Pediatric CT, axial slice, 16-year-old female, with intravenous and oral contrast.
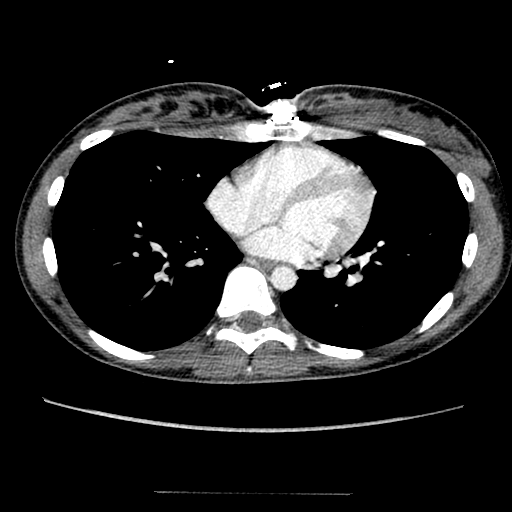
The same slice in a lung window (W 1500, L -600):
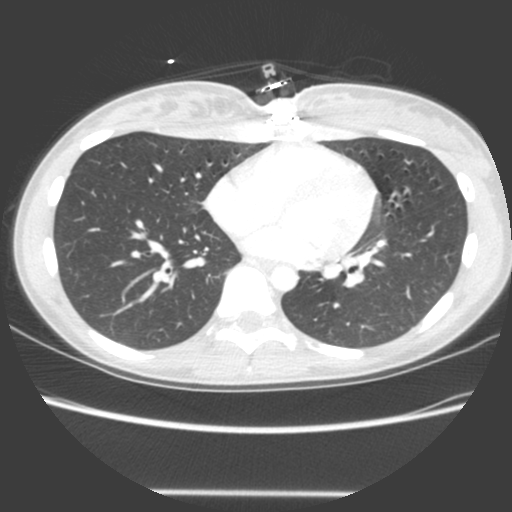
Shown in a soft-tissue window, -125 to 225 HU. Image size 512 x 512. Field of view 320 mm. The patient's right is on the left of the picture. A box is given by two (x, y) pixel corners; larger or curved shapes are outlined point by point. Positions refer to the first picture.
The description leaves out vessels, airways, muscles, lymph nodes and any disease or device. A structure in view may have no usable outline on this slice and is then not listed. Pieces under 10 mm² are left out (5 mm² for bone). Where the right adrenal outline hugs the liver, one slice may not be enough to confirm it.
On this slice:
[{"structure": "right lung", "location": ["outline (130, 132) (264, 145) (222, 175) (200, 203) (241, 256) (224, 273) (221, 294) (211, 316) (190, 337) (158, 349) (137, 349) (91, 327) (74, 308) (62, 286) (54, 245) (54, 213) (76, 161) (92, 147) with a hole (133, 231) (144, 232) (146, 237) (141, 240) (133, 238) with a hole (148, 239) (164, 246) (170, 254) (171, 271) (176, 276) (170, 288) (165, 282) (160, 282) (149, 296) (139, 302) (153, 282) (153, 272) (164, 261) (156, 252) (149, 250) with a hole (205, 247) (208, 250) (202, 266) (183, 267) (185, 261) (202, 254)"], "area": "119.1 cm²"},
{"structure": "right breast", "location": ["outline (188, 82) (233, 88) (249, 100) (253, 112) (243, 120) (216, 123) (146, 119) (107, 125) (88, 132) (83, 132) (79, 127) (94, 111) (126, 96)"], "area": "20.7 cm²"},
{"structure": "heart", "location": ["outline (295, 142) (317, 144) (345, 158) (363, 173) (372, 190) (371, 210) (363, 231) (345, 253) (324, 265) (301, 266) (251, 255) (216, 221) (208, 207) (208, 198) (214, 187) (237, 166) (268, 148)"], "area": "59.7 cm²"},
{"structure": "spinal canal", "location": ["(237, 311)-(260, 333)"]},
{"structure": "esophagus", "location": ["(258, 260)-(274, 271)"]},
{"structure": "left lung", "location": ["outline (367, 137) (384, 138) (428, 150) (457, 183) (467, 207) (467, 233) (453, 282) (412, 327) (378, 345) (345, 347) (325, 343) (301, 331) (286, 316) (280, 301) (298, 283) (301, 270) (319, 272) (326, 280) (342, 273) (345, 277) (343, 284) (352, 288) (364, 280) (366, 266) (370, 263) (384, 264) (373, 257) (386, 245) (384, 239) (369, 245) (363, 252) (354, 249) (373, 216) (378, 190) (359, 163) (325, 144) (332, 140)"], "area": "83.8 cm²"},
{"structure": "left breast", "location": ["outline (330, 85) (392, 91) (447, 110) (482, 141) (492, 159) (493, 174) (489, 178) (480, 177) (448, 150) (417, 135) (378, 125) (315, 117) (299, 109) (297, 99) (303, 91)"], "area": "27.5 cm²"},
{"structure": "bones", "location": ["(43, 238)-(57, 275)", "(47, 176)-(63, 205)", "outline (100, 130) (110, 130) (111, 134) (102, 141) (85, 149) (82, 149) (80, 146) (82, 140) (90, 134)", "outline (90, 331) (117, 344) (142, 354) (150, 355) (152, 357) (142, 360) (130, 360) (121, 358) (110, 353) (97, 344) (89, 334)", "outline (268, 327) (276, 328) (285, 334) (291, 335) (294, 338) (293, 348) (291, 349) (283, 341) (270, 339) (262, 342) (250, 353) (248, 353) (235, 342) (227, 339) (219, 339) (216, 336) (217, 333) (224, 328) (230, 328) (248, 334)", "(218, 268)-(274, 317)", "(247, 124)-(306, 141)", "outline (324, 344) (339, 348) (359, 350) (362, 354) (357, 358) (350, 359) (329, 356) (317, 350) (321, 345)", "outline (386, 130) (417, 138) (421, 140) (423, 144) (408, 143) (380, 133)", "outline (448, 293) (452, 295) (452, 301) (449, 307) (435, 322) (426, 329) (421, 331) (420, 329) (425, 317) (436, 304)", "(457, 173)-(474, 201)", "(462, 234)-(477, 266)"]},
{"structure": "skin surface", "location": ["outline (178, 82) (222, 84) (260, 103) (315, 86) (356, 84) (412, 94) (441, 106) (480, 138) (493, 161) (510, 214) (510, 277) (480, 315) (450, 341) (418, 359) (366, 375) (291, 383) (208, 385) (143, 377) (92, 359) (45, 319) (22, 284) (14, 253) (20, 204) (40, 164) (84, 118) (128, 94)"]}]